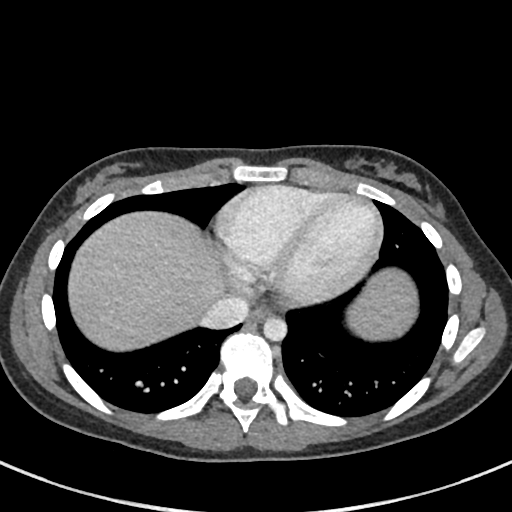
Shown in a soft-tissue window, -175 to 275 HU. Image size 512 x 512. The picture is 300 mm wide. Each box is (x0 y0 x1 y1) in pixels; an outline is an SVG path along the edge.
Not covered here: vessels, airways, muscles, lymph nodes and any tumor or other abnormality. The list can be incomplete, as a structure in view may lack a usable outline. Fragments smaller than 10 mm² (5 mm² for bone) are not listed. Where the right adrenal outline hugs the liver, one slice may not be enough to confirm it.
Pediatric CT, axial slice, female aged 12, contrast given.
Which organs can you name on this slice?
Vertebral canal, right lung, left lung, heart, esophagus, right breast, left breast and liver.
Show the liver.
Outline M139 211L170 213L198 227L219 256L226 292L189 329L137 349L113 351L94 343L79 328L68 299L69 273L77 251L90 235L119 216Z; outline M386 268L401 269L412 279L418 293L417 315L410 327L396 337L388 339L360 337L346 325L345 313L367 282Z; area 71.7 cm².
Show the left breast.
Outline M352 156H365L387 160L410 171L423 180L435 192L447 217L444 220L439 219L408 186L399 181L347 169L344 166V161Z; area 6.6 cm².
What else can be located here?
Vertebral canal: outline M240 380H251L256 385V390L251 396L243 398L236 393L235 385Z
Right lung: outline M225 184L236 187L204 226L168 211H129L96 228L73 255L66 284L69 313L80 333L102 350L132 352L195 328L228 332L219 344L217 365L201 388L187 400L153 412L115 405L99 395L73 367L58 335L53 293L56 270L64 250L90 219L114 202L132 196Z; area 45.2 cm²
Left lung: outline M378 202L403 215L434 248L447 284V316L429 366L397 400L360 415L328 413L309 404L284 369L282 343L288 334L287 314L327 308L344 300L339 315L343 331L364 343L381 344L404 337L421 312L420 291L412 275L399 265H377L384 239V222Z; area 53.8 cm²
Heart: outline M263 183L295 184L354 194L369 199L375 205L382 223L381 244L369 268L353 286L323 301L281 306L249 297L232 284L215 245L210 223L232 197L250 186Z; area 57.4 cm²
Esophagus: outline M258 306L269 307L271 310V315L263 323L259 325H251L247 323L246 318L250 311Z; area 1.3 cm²
Right breast: outline M121 160H138L142 162V165L140 167L128 170L119 177L111 180L97 190L78 207L72 209H68L66 207L71 194L80 183L105 166Z; area 4.3 cm²
Bone: outline M45 294H47L51 298L55 315L54 325L50 329L46 327L41 311V302Z; outline M59 240L63 242V251L55 268L51 269L48 265L49 253L54 244Z; outline M65 364L71 367L98 396L110 413L102 411L93 406L77 392L68 380L64 372L63 367Z; outline M107 194H113L112 200L99 212L87 219H84L83 215L89 206L97 199Z; (142 180 163 193); outline M240 333L258 336L269 347L272 353V371L268 387L276 401L283 406L287 422L280 423L276 412L268 403L252 399L258 386L254 379L246 375L233 383L236 398L232 403L244 410L257 409L247 431L243 430L232 409L220 397L224 388L222 382L199 411L175 419H159L158 415L162 412L179 406L195 396L213 373L221 375L226 371L222 361V347L229 338Z; outline M238 166L284 168L286 171L284 177L278 180H239L234 176V171Z; outline M279 375L290 389L305 404L325 414L341 418L345 421V423L341 425L330 426L316 424L302 419H293L290 416V409L286 400L274 385V382Z; outline M361 183L371 186L388 195L394 201V203H386L365 194L358 193V185Z; outline M425 378L429 379V383L423 394L411 406L400 414L390 419H385V417L395 404L415 385Z; outline M423 222L428 223L438 233L441 238L440 247H436L426 236L421 227V224Z; outline M453 315L457 316L458 318V328L453 343L449 348H446L442 343V335L448 320Z; outline M450 265H452L458 271L460 277L461 289L458 293H452L448 286L446 270Z; outline M476 329L483 330V334L480 340L460 361L457 362L454 359L455 353L460 347L465 337L470 332Z
Body surface (skin): outline M304 144L375 146L393 150L418 162L452 193L479 236L510 272V376L484 401L441 429L373 451L289 462L206 463L163 457L77 433L49 420L22 398L1 372V275L42 209L66 181L103 157L134 148H276Z